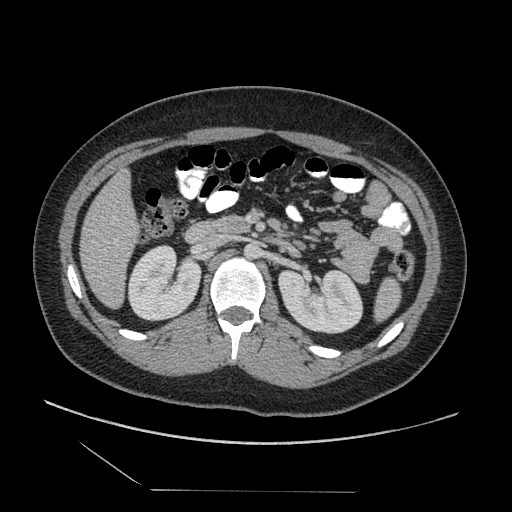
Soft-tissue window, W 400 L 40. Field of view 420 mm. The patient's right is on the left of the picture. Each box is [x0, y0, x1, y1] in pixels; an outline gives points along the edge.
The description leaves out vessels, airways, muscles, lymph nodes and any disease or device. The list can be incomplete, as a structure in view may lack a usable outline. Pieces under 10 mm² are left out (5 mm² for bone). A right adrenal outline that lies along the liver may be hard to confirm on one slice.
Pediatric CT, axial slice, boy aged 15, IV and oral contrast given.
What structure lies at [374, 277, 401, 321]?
Spleen.
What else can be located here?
Spinal canal: [225, 307, 247, 324]
Liver: outline 119,169 129,170 130,198 140,232 127,263 123,302 118,308 110,308 96,297 86,279 80,258 80,235 90,204
Pancreas: [213, 215, 249, 232]
Duodenum: [184, 220, 215, 243]; outline 269,237 277,237 287,240 299,251 300,255 295,257 282,245 267,241 267,238
Small intestine: outline 275,142 286,142 296,148 299,156 296,164 263,181 246,178 240,188 239,199 232,207 211,215 202,202 194,198 187,199 180,192 174,175 174,164 192,146 202,143 223,146 238,160 246,161; [285, 202, 304, 223]; outline 313,155 324,157 331,166 343,162 358,166 370,178 381,181 394,202 403,202 405,206 412,225 410,234 401,238 403,247 379,250 366,283 357,282 345,268 330,262 338,253 333,249 335,235 322,231 316,224 318,221 347,219 354,223 357,232 367,236 379,222 360,213 365,201 363,193 335,201 332,199 335,189 327,177 312,179 303,170 303,161
Large intestine: [139, 185, 188, 246]; [386, 250, 414, 281]
Right kidney: outline 161,245 170,246 175,252 175,266 167,286 170,287 174,283 178,269 186,258 194,260 199,265 199,284 192,301 177,315 162,319 143,319 135,314 130,306 128,297 130,278 139,259 152,248
Left kidney: outline 333,269 345,272 352,280 361,301 361,317 352,327 342,332 310,329 288,311 280,290 279,274 283,270 296,272 303,278 309,289 316,296 321,297 322,280
Skeleton: outline 69,266 73,268 76,275 81,296 78,296 76,294 70,284 68,278; [119, 330, 145, 340]; outline 234,258 243,259 255,266 261,276 265,291 259,305 259,321 255,321 248,332 240,334 237,352 235,357 232,358 231,337 221,328 218,319 237,326 251,320 254,314 242,305 230,305 218,312 214,306 210,289 219,267 224,262; [310, 346, 339, 357]; outline 400,322 402,326 399,332 386,343 378,345 381,339 396,324
Outer skin contour: outline 225,86 295,88 332,96 369,110 409,136 429,158 447,187 465,240 467,268 463,296 451,329 438,351 410,381 389,395 342,415 316,419 283,415 266,417 227,409 197,409 114,389 76,367 54,341 36,292 32,249 42,203 59,171 86,141 121,116 163,98